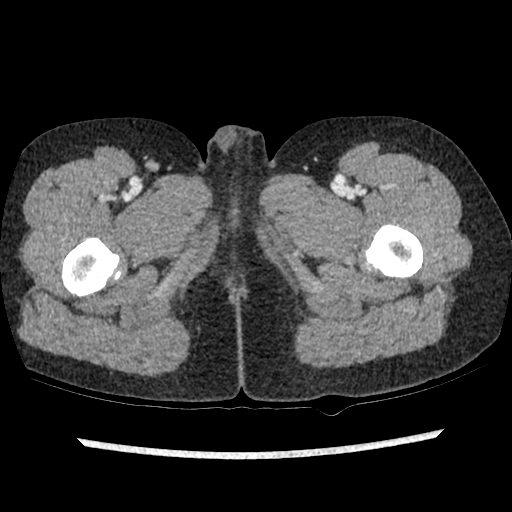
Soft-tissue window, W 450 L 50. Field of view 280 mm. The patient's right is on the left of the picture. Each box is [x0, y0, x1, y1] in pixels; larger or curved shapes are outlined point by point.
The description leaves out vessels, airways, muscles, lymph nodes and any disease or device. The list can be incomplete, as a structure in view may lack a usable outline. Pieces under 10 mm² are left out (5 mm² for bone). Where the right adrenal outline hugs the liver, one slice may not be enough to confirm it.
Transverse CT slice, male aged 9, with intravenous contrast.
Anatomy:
Gonad (testis): [214, 125, 236, 148]
Right proximal femur: [62, 238, 119, 295]
Left proximal femur: [365, 225, 422, 276]
Outer skin contour: outline 346,116 407,118 442,133 468,158 510,224 510,298 497,335 473,361 449,375 402,391 365,398 325,397 298,403 264,403 239,397 213,403 132,399 67,385 36,373 26,364 1,299 0,239 1,212 20,158 34,139 48,130 73,122 134,117 168,124 198,144 206,142 222,125 241,126 255,131 267,144 276,147 309,124